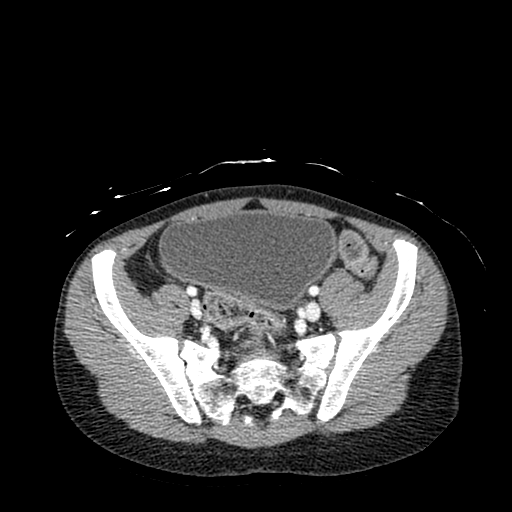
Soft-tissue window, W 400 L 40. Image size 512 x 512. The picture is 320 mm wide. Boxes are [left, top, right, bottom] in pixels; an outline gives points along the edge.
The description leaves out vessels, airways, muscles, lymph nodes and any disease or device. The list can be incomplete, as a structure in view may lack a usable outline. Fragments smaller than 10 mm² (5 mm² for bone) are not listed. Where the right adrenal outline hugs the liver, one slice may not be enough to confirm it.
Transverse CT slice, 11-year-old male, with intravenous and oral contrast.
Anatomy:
| Organ or tissue | Where |
|---|---|
| Bladder | outline 256,210 314,218 333,230 336,251 332,263 306,286 291,307 274,310 180,279 166,271 160,258 159,243 171,226; area 49.8 cm² |
| Large bowel | outline 207,290 238,298 279,314 284,318 286,328 279,335 255,329 245,324 225,330 205,318 202,301; [339, 229, 376, 279]; area 14.0 cm² |
| Bone | outline 108,249 115,252 112,280 116,297 133,326 150,337 175,338 179,357 186,340 216,350 218,356 211,365 216,375 233,370 241,356 257,352 272,352 289,368 301,354 296,345 298,341 330,333 335,338 333,355 323,369 325,383 319,388 316,403 305,413 284,407 275,419 272,414 285,399 279,391 263,403 237,393 230,398 233,408 227,423 223,424 221,419 211,417 194,397 200,421 186,421 177,413 142,356 101,308 93,281 92,258; outline 397,239 409,242 417,248 414,287 410,300 362,362 339,410 324,421 317,415 329,375 335,365 341,341 339,332 367,328 385,311 397,279 398,259 393,246 |
| Body surface (skin) | outline 257,184 308,188 391,218 417,233 439,259 449,280 459,317 462,350 459,402 448,423 412,455 382,467 341,476 304,477 282,473 217,478 182,476 143,467 114,455 88,438 64,409 54,380 52,339 62,286 80,254 111,228 173,200 216,188 |